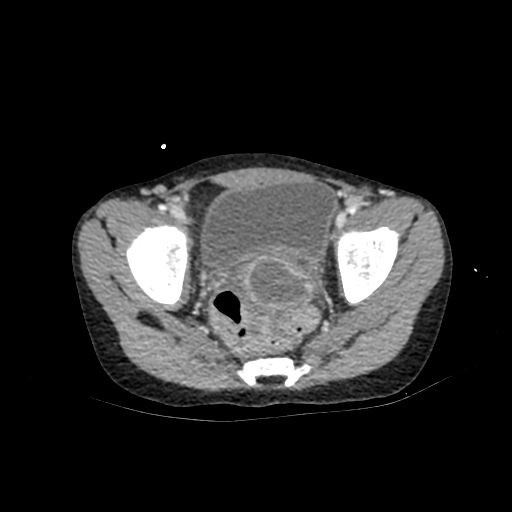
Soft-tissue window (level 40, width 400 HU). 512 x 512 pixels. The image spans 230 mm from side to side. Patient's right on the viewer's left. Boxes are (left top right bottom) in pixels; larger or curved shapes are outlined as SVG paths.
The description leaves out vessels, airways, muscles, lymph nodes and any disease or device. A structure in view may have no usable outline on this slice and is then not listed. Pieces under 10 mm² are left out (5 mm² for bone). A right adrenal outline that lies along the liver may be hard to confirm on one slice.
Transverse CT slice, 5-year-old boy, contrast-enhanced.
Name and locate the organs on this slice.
[{"structure": "urinary bladder", "location": ["outline M290 179L318 181L335 193L336 207L320 260L265 249L227 266H210L203 261V223L210 204L218 195L235 188Z"]},
{"structure": "rectum", "location": ["outline M220 288L234 289L256 311L266 316L277 315L289 308L305 304L313 305L320 311L319 323L297 346L288 351L239 357L224 345L209 320L208 302Z"]},
{"structure": "bones", "location": ["outline M160 226L175 227L183 233L186 240L187 257L182 289L179 298L172 304L156 301L140 287L130 269L126 255L133 241L146 228Z", "outline M268 358H287L292 361L293 368L295 370L301 368L304 365L310 367L307 372L300 375L293 384L289 386L285 384V381L288 378L285 374H259L254 377L255 383L252 385L248 384L239 375L238 372L244 368V365L246 363Z", "outline M381 227H386L397 234V251L393 263L385 279L368 296L352 303L344 294L338 264V243L344 234L367 232Z"]},
{"structure": "skin surface", "location": ["outline M233 153L282 154L316 162L411 192L437 211L451 250L449 294L431 352L420 372L406 387L381 398L328 405L183 408L134 395L106 372L92 345L74 278L72 241L80 219L92 205L114 190L198 160Z"]}]